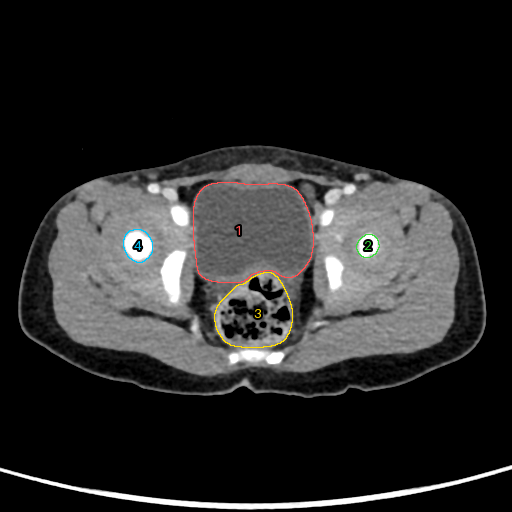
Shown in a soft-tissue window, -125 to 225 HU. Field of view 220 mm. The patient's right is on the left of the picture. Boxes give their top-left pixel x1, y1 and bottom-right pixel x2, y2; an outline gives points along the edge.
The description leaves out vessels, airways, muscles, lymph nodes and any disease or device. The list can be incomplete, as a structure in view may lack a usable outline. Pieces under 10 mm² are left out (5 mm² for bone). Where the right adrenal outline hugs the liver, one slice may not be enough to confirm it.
CT, axial slice, boy aged 2, with contrast.
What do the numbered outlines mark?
1: urinary bladder
2: left femoral head
3: rectum
4: right femoral head
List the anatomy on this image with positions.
Urinary bladder at outline [217, 182, 277, 183, 298, 191, 311, 219, 313, 247, 309, 261, 297, 275, 284, 277, 265, 270, 241, 282, 217, 282, 198, 273, 193, 240, 194, 201, 204, 186]. The rectum is at outline [263, 272, 271, 272, 277, 276, 287, 293, 292, 308, 289, 333, 283, 341, 271, 346, 230, 345, 222, 339, 216, 329, 216, 307, 236, 285]. The right femoral head is at x1=123 y1=229 x2=152 y2=262. The left femoral head is at x1=356 y1=234 x2=379 y2=257. Other bones: x1=161 y1=250 x2=185 y2=302; x1=171 y1=206 x2=187 y2=225; x1=229 y1=350 x2=283 y2=363; x1=322 y1=211 x2=333 y2=225; x1=326 y1=257 x2=342 y2=289. Skin surface at outline [250, 144, 290, 148, 374, 168, 423, 184, 447, 198, 461, 213, 470, 230, 484, 289, 485, 323, 471, 350, 416, 379, 383, 389, 319, 397, 245, 390, 188, 395, 155, 391, 95, 375, 53, 354, 26, 333, 18, 311, 20, 279, 37, 228, 57, 200, 73, 188, 101, 176, 158, 166, 217, 148].